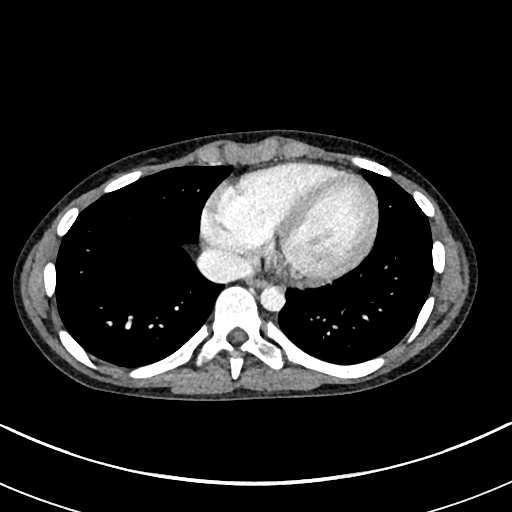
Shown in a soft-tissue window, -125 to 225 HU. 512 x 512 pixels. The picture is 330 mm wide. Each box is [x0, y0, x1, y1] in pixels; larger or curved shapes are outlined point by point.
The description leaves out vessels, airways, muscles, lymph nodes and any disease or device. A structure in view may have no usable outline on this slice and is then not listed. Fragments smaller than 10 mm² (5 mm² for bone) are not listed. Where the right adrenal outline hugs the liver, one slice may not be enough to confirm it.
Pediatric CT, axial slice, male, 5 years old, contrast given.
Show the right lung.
Outline 184,166 231,168 203,204 196,240 185,241 180,246 207,280 222,287 201,326 173,352 143,365 112,363 85,349 62,321 56,300 56,259 60,245 79,214 102,196 146,176 with a hole 129,315 134,318 126,330 123,326; about 100.1 cm² on this slice.
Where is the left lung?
Outline 365,171 392,180 425,215 431,235 431,283 415,320 394,345 362,361 337,363 299,347 282,330 278,316 286,304 289,290 304,293 332,286 357,268 376,245 380,200 365,177; about 60.2 cm² on this slice.
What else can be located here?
Spinal canal: outline 235,328 242,329 246,333 246,340 238,345 230,343 227,339 229,332
Heart: outline 281,161 311,161 348,170 360,176 375,195 377,225 371,246 356,265 334,279 311,285 281,283 223,263 202,243 202,214 215,189 243,170; about 73.4 cm² on this slice
Esophagus: [246, 278, 267, 288]
Skeleton: outline 49,263 53,265 55,271 55,285 51,295 47,294 43,279 44,269; outline 73,208 77,210 77,215 69,228 63,234 60,235 57,231 57,226 63,216; outline 62,331 67,333 82,348 94,367 91,367 81,362 66,349 60,339 60,332; outline 132,172 140,173 135,180 111,191 105,190 105,188 111,182; outline 203,326 206,327 207,334 196,345 191,355 185,362 171,369 144,378 136,378 131,375 133,371 141,367 163,360 173,354 196,334; outline 233,287 242,288 252,296 260,321 259,335 279,350 282,362 279,368 270,366 255,354 241,348 249,339 249,336 243,328 237,325 225,337 232,348 231,350 221,348 211,357 198,362 198,356 204,345 214,335 216,303 225,290; [230, 358, 242, 378]; outline 269,323 278,329 298,349 323,362 340,366 360,364 379,358 382,359 383,362 372,372 355,378 342,378 306,367 291,360 283,347 274,338 268,335 267,325; outline 356,158 368,160 379,164 386,168 390,174 383,175 370,169 361,167 354,162 354,159; outline 430,298 433,298 433,306 431,311 421,329 409,341 410,336 416,326 418,316 424,304; outline 415,192 419,192 430,202 434,210 432,215 427,215 419,206 414,198; outline 436,242 439,242 444,247 444,267 440,272 435,269 432,257 432,249
Outer skin contour: outline 274,129 329,134 373,146 409,165 445,200 471,242 477,265 477,285 463,323 443,349 419,369 389,383 354,393 320,397 230,401 154,399 94,389 56,367 26,331 18,315 12,289 18,256 50,210 88,176 126,156 201,136